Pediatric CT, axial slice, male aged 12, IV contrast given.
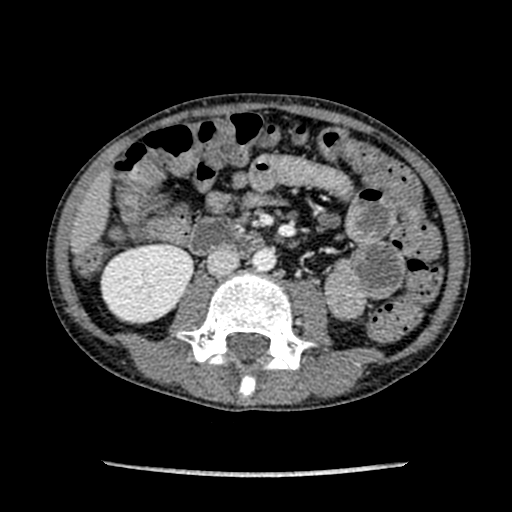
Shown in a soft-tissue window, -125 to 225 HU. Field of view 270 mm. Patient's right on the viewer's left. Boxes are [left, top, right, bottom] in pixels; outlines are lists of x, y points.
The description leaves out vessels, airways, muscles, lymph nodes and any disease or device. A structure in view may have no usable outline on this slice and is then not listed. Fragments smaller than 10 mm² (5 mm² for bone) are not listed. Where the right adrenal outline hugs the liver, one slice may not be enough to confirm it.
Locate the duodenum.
Outline 206,219 225,220 240,234 258,238 264,242 264,245 248,257 242,257 234,250 228,248 215,250 201,255 195,254 189,248 188,239 193,228 199,222.
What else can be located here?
Liver: outline 108,167 111,168 111,187 105,228 99,238 90,247 80,253 73,253 71,250 71,233 76,214 91,184 96,177
Small intestine: outline 264,153 297,156 334,168 344,173 355,188 371,187 392,201 396,221 382,239 401,254 405,266 403,282 392,295 369,297 361,315 353,320 334,317 325,297 324,280 335,262 348,259 356,247 345,227 350,206 332,193 316,187 278,183 266,192 285,199 286,204 261,204 224,214 210,213 205,209 205,195 192,178 198,160 220,171 212,190 243,196 252,187 247,185 234,189 232,174 245,171 256,157
Large intestine: outline 238,111 257,112 267,122 279,125 281,138 269,147 254,146 242,165 219,168 196,158 186,175 168,175 165,178 163,190 175,200 188,204 192,212 186,242 181,245 155,239 124,239 113,248 93,277 84,279 79,276 72,262 74,257 85,254 105,240 110,226 120,219 115,170 136,139 166,124 197,121; outline 291,122 298,122 306,127 309,136 308,140 304,144 297,146 292,145 292,140 289,133 289,126; outline 331,125 342,128 353,139 396,157 417,175 423,188 425,219 433,223 441,236 441,250 434,260 443,268 439,291 424,306 419,322 407,334 393,341 377,340 366,328 371,314 399,296 406,285 407,259 390,238 398,223 397,207 390,196 365,183 345,159 333,160 321,152 317,136
Right kidney: outline 147,244 165,244 181,249 191,258 193,269 185,290 167,313 149,322 132,323 116,317 108,309 102,298 100,278 104,267 113,257
Bones: outline 246,274 265,279 278,287 289,305 292,333 303,343 312,344 300,352 296,368 268,367 274,358 270,353 271,340 256,331 230,332 225,337 226,350 220,355 220,363 210,362 216,353 204,361 197,360 193,347 178,339 179,333 193,332 204,324 212,298 223,284; [240, 376, 254, 395]
Skin surface: outline 238,93 318,97 374,117 408,140 433,163 461,207 470,242 470,273 459,316 443,344 427,362 373,395 344,405 309,411 229,412 212,409 141,387 110,373 82,351 56,314 46,278 46,246 56,207 76,173 108,142 171,106 205,96